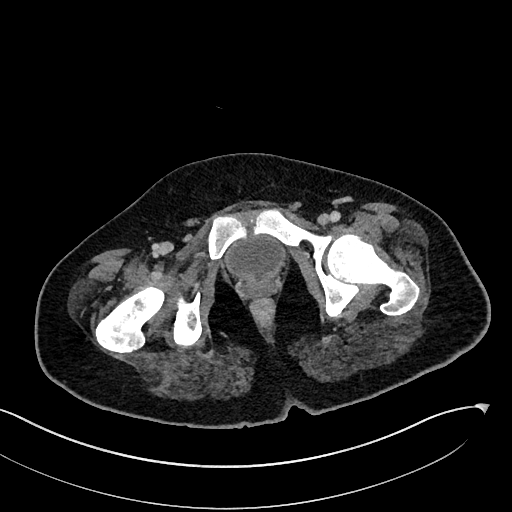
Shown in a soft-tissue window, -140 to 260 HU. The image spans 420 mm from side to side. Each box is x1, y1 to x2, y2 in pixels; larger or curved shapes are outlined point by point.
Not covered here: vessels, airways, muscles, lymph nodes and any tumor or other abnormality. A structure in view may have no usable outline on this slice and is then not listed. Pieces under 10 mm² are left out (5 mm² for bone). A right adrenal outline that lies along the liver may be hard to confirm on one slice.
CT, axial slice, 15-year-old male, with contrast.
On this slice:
Right proximal femur at outline [149, 287, 157, 287, 163, 291, 163, 302, 159, 309, 139, 329, 144, 337, 142, 346, 125, 352, 113, 351, 102, 346, 96, 337, 98, 324, 125, 300]; 17.6 cm². Urinary bladder at x1=225 y1=234 x2=285 y2=277; 14.4 cm². Prostate: x1=240 y1=277 x2=277 y2=297; 4.3 cm². Rectum: x1=250 y1=297 x2=275 y2=323; 3.6 cm². Left proximal femur: outline [344, 235, 359, 236, 362, 242, 373, 246, 376, 255, 389, 268, 405, 273, 417, 286, 419, 292, 413, 305, 407, 311, 397, 315, 388, 315, 381, 311, 380, 306, 390, 300, 392, 291, 390, 286, 375, 282, 346, 282, 330, 272, 327, 265, 328, 252, 332, 244]; 23.0 cm². The other bones are at x1=173 y1=293 x2=202 y2=345; x1=209 y1=217 x2=245 y2=259; outline [269, 210, 279, 212, 288, 221, 311, 234, 331, 237, 321, 257, 322, 271, 326, 275, 333, 276, 342, 282, 352, 283, 358, 288, 357, 292, 336, 316, 330, 316, 325, 309, 325, 293, 315, 269, 316, 261, 313, 244, 308, 239, 303, 238, 297, 245, 288, 245, 271, 234, 255, 233, 257, 218, 263, 212]. The skin surface is at outline [244, 152, 282, 156, 367, 178, 394, 188, 435, 212, 452, 231, 487, 293, 491, 313, 480, 340, 450, 363, 375, 397, 325, 413, 293, 409, 279, 421, 256, 427, 205, 429, 129, 417, 91, 405, 53, 382, 40, 366, 34, 342, 36, 305, 52, 269, 85, 238, 165, 175, 193, 162].